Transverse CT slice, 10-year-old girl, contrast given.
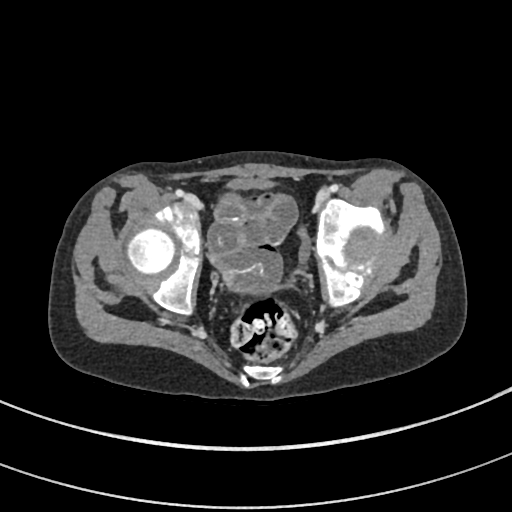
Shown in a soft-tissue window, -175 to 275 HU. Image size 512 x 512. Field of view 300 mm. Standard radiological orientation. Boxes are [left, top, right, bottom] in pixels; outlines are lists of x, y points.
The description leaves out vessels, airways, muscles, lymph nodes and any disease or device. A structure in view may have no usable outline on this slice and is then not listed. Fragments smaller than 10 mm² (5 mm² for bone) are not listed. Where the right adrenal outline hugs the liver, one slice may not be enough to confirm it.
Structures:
| Label | Position |
|---|---|
| Small bowel | outline 267,191 288,194 298,207 296,223 276,246 283,261 281,281 273,291 261,296 231,291 221,272 212,264 208,252 207,231 214,220 213,209 222,194 235,193 245,198; [296, 226, 311, 264]; area 26.4 cm² |
| Rectum | outline 268,295 273,296 286,308 298,335 281,356 263,364 245,359 242,353 230,344 230,327 240,315 245,303; area 11.6 cm² |
| Upper right femur | [128, 229, 174, 273]; area 5.6 cm² |
| Remaining bones | outline 183,257 195,258 197,261 189,297 190,310 187,313 179,313 164,307 155,299 154,296 161,284 177,269 180,260; [157, 208, 180, 220]; [175, 224, 199, 252]; [246, 366, 278, 381]; outline 332,200 342,200 362,208 372,207 379,213 383,225 381,231 376,231 366,225 359,225 349,233 342,249 344,265 338,269 342,272 357,274 361,277 362,283 359,293 354,299 339,305 333,304 330,300 323,260 317,249 320,216 |
| Body surface (skin) | outline 242,150 275,150 331,161 382,158 416,174 443,203 461,252 467,313 461,334 454,344 426,365 395,377 277,401 205,399 143,391 87,375 62,359 54,348 48,329 48,294 56,247 68,215 80,197 99,180 132,164 175,163 |